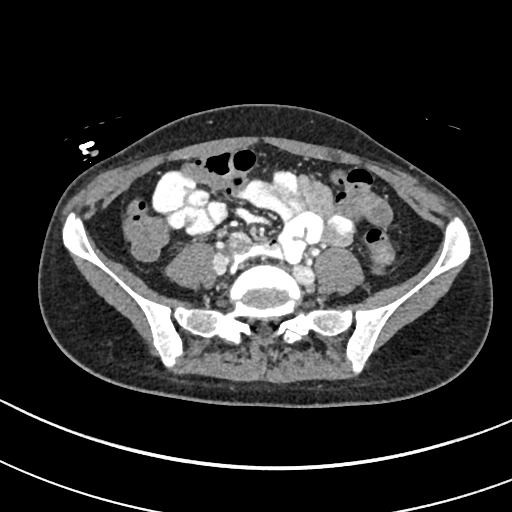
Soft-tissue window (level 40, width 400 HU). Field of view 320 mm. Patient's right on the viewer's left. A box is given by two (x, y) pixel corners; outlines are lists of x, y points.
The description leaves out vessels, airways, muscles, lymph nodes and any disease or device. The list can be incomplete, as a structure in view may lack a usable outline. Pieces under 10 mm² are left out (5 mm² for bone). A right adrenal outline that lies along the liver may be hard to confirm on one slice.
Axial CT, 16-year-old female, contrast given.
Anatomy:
Small intestine: outline (170, 169) (178, 170) (193, 181) (198, 190) (209, 194) (209, 199) (212, 202) (224, 203) (228, 212) (227, 217) (219, 225) (201, 235) (191, 237) (182, 227) (173, 228) (167, 218) (162, 213) (154, 211) (151, 206) (152, 193) (159, 178); outline (277, 170) (287, 170) (296, 175) (303, 172) (327, 185) (332, 191) (333, 210) (354, 224) (354, 237) (346, 247) (325, 242) (312, 243) (306, 247) (298, 264) (268, 256) (251, 257) (242, 261) (231, 274) (228, 272) (230, 256) (226, 247) (229, 234) (243, 232) (255, 241) (276, 237) (282, 231) (283, 220) (279, 213) (255, 207) (246, 199) (234, 198) (254, 178) (271, 182); outline (237, 207) (243, 207) (255, 215) (259, 215) (266, 218) (271, 222) (271, 224) (265, 225) (256, 221) (244, 222) (234, 211)
Large intestine: (121, 196)-(170, 262); (180, 147)-(259, 196); outline (355, 166) (365, 168) (373, 174) (375, 181) (371, 190) (385, 199) (393, 212) (387, 227) (387, 234) (395, 257) (387, 266) (384, 275) (373, 273) (369, 268) (370, 260) (362, 235) (370, 222) (364, 218) (356, 223) (346, 215) (338, 213) (334, 208) (335, 193) (345, 188) (332, 183) (329, 175) (336, 168) (346, 170)
Bones: outline (71, 213) (81, 222) (85, 236) (94, 253) (114, 275) (143, 298) (169, 308) (169, 318) (181, 341) (181, 353) (174, 358) (175, 361) (172, 365) (169, 366) (164, 363) (162, 356) (154, 345) (146, 315) (135, 299) (109, 273) (93, 262) (75, 254) (65, 245) (63, 229); outline (267, 265) (283, 270) (295, 280) (299, 297) (294, 300) (290, 312) (266, 317) (235, 316) (234, 319) (247, 324) (250, 331) (248, 334) (240, 331) (238, 342) (216, 333) (208, 337) (197, 335) (185, 329) (176, 318) (174, 314) (179, 307) (186, 310) (214, 311) (225, 316) (236, 308) (238, 301) (257, 309) (283, 305) (292, 298) (286, 290) (275, 287) (249, 289) (239, 299) (233, 299) (230, 295) (234, 283) (245, 271) (256, 266); outline (320, 310) (341, 313) (349, 310) (351, 312) (351, 321) (346, 328) (332, 335) (319, 333) (316, 330) (310, 328) (299, 339) (296, 339) (292, 342) (288, 341) (288, 337) (285, 338) (285, 330) (281, 333) (277, 332) (283, 322) (291, 320) (300, 314) (306, 316) (313, 311); outline (456, 218) (463, 224) (469, 238) (470, 251) (468, 256) (461, 263) (434, 276) (407, 297) (390, 314) (379, 331) (361, 369) (355, 371) (353, 363) (348, 357) (347, 348) (348, 342) (356, 329) (356, 312) (386, 306) (414, 288) (438, 261) (444, 246) (446, 229)
Skin surface: outline (234, 104) (301, 106) (344, 120) (436, 180) (463, 204) (479, 231) (487, 255) (493, 311) (479, 352) (456, 377) (421, 395) (373, 405) (307, 409) (215, 405) (152, 395) (115, 385) (83, 369) (58, 346) (40, 310) (38, 268) (48, 225) (66, 189) (89, 168) (157, 128) (195, 112)